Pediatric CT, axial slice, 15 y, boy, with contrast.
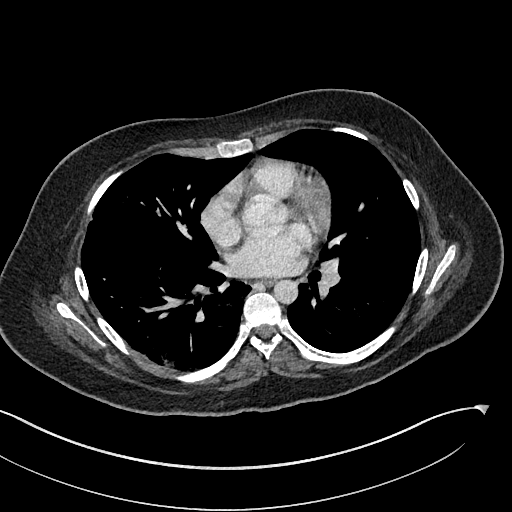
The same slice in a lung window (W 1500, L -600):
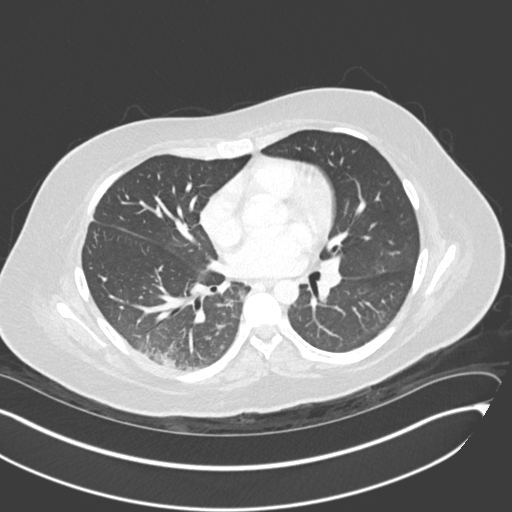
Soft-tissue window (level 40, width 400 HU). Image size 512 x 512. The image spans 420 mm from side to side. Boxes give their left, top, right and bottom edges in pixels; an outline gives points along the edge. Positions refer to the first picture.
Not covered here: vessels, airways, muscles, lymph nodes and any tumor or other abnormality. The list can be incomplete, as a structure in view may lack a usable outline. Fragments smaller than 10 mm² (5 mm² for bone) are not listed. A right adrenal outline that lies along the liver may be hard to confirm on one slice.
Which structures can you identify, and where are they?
The spinal canal is at outline (261, 325) (269, 325) (273, 328) (272, 334) (269, 337) (262, 338) (258, 335) (255, 329). Right lung at outline (161, 153) (206, 160) (252, 155) (249, 163) (210, 198) (200, 215) (200, 223) (217, 252) (217, 259) (209, 266) (228, 280) (243, 282) (250, 290) (244, 299) (239, 328) (231, 346) (215, 362) (193, 370) (182, 371) (156, 363) (133, 349) (95, 306) (80, 261) (86, 228) (103, 194) (125, 171) (144, 158) with a hole (199, 283) (206, 288) (205, 293) (194, 289). Left lung at outline (299, 130) (342, 132) (368, 142) (399, 177) (419, 227) (419, 254) (403, 304) (384, 329) (366, 343) (348, 351) (327, 351) (311, 345) (294, 330) (288, 318) (288, 309) (298, 297) (299, 286) (309, 282) (309, 274) (316, 271) (319, 274) (317, 294) (322, 302) (342, 279) (338, 271) (340, 257) (334, 255) (322, 259) (320, 254) (324, 248) (330, 250) (339, 246) (348, 234) (344, 231) (331, 238) (328, 236) (332, 226) (332, 191) (317, 167) (303, 161) (269, 157) (261, 152) (269, 144) with a hole (362, 200) (365, 204) (364, 208) (357, 212) (357, 207) with a hole (312, 295) (318, 302) (314, 310) (309, 304). Heart: outline (263, 159) (280, 159) (309, 166) (321, 176) (327, 187) (330, 219) (325, 237) (313, 261) (297, 275) (275, 278) (239, 275) (223, 260) (201, 223) (201, 216) (211, 199) (241, 171). The esophagus is at left=266, top=280, right=276, bottom=287. The skeleton is at outline (59, 303) (65, 304) (70, 311) (104, 345) (98, 342) (84, 327) (82, 327) (78, 321) (70, 317) (64, 317) (58, 311) (57, 305); outline (77, 268) (80, 269) (82, 272) (87, 286) (86, 299) (80, 294) (76, 285) (75, 271); outline (117, 173) (119, 174) (109, 184) (92, 208) (88, 211) (92, 197) (97, 189) (105, 180); outline (99, 318) (105, 321) (120, 337) (127, 353) (116, 346) (103, 332) (98, 323); outline (255, 294) (271, 296) (279, 308) (280, 318) (286, 320) (289, 326) (306, 343) (324, 352) (333, 354) (351, 352) (371, 342) (390, 328) (393, 328) (393, 331) (370, 354) (357, 361) (342, 364) (306, 357) (277, 323) (261, 323) (249, 329) (235, 355) (220, 370) (196, 381) (179, 379) (181, 376) (211, 366) (230, 350) (240, 335) (240, 327) (247, 321) (244, 314) (246, 301); outline (242, 139) (247, 139) (251, 143) (252, 148) (249, 151) (232, 156) (220, 155) (219, 144) (222, 142) (234, 142); outline (276, 334) (279, 334) (281, 336) (281, 339) (270, 352) (268, 358) (250, 341) (251, 338) (254, 336) (260, 340) (261, 345) (270, 345) (273, 343) (272, 338); outline (335, 128) (347, 128) (362, 134) (366, 138) (365, 139) (359, 137) (346, 131) (335, 130); outline (404, 180) (407, 180) (415, 190) (418, 200) (417, 207) (414, 206) (404, 187); outline (424, 250) (427, 251) (427, 263) (423, 277) (417, 289) (414, 291) (413, 284) (416, 273) (416, 267) (420, 255); outline (450, 247) (452, 247) (451, 249) (453, 251) (452, 259) (437, 278) (433, 287) (429, 292) (427, 292) (438, 266). Outer skin contour at outline (323, 88) (371, 92) (404, 109) (426, 128) (491, 209) (503, 243) (501, 277) (489, 306) (464, 334) (387, 377) (344, 395) (271, 411) (244, 411) (221, 416) (149, 415) (109, 405) (42, 373) (21, 359) (1, 339) (1, 268) (22, 232) (42, 185) (66, 155) (101, 134) (135, 122) (219, 116) (290, 94).